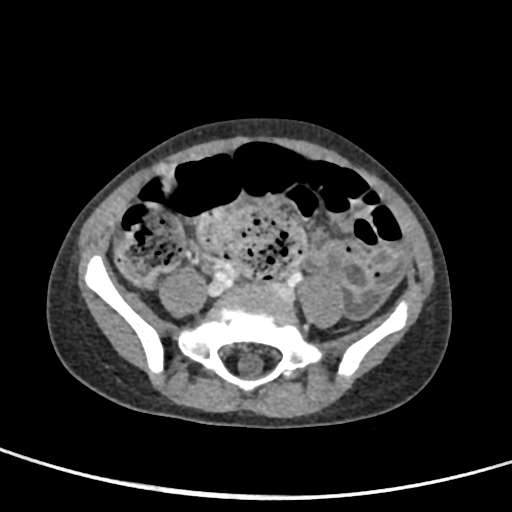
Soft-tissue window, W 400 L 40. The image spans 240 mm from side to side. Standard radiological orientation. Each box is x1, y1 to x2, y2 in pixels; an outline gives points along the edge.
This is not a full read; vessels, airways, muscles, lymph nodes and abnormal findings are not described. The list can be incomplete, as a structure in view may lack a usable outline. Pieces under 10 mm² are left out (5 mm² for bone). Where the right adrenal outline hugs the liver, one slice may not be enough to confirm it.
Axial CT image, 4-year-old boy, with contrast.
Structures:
- Small bowel: outline [311, 157, 344, 164, 359, 172, 392, 208, 403, 231, 406, 245, 403, 274, 380, 305, 362, 319, 355, 320, 345, 315, 338, 286, 328, 275, 304, 268, 315, 230, 322, 229, 338, 239, 349, 235, 342, 232, 323, 211, 305, 220, 288, 203, 272, 205, 263, 201, 282, 196, 297, 184, 317, 191, 320, 183, 309, 159]; area 25.0 cm²
- Large bowel: outline [249, 140, 270, 140, 288, 146, 301, 153, 313, 168, 317, 189, 298, 182, 284, 193, 259, 200, 290, 215, 302, 227, 307, 239, 307, 252, 300, 264, 277, 280, 246, 277, 200, 246, 196, 236, 200, 213, 179, 219, 185, 235, 182, 257, 173, 270, 157, 275, 153, 288, 142, 288, 126, 279, 114, 264, 113, 237, 125, 208, 138, 201, 135, 198, 137, 190, 154, 175, 161, 174, 165, 178, 166, 172, 178, 162, 217, 152, 231, 155, 236, 147]; area 43.5 cm²
- Bone: outline [94, 256, 101, 258, 107, 276, 121, 298, 156, 332, 162, 348, 162, 369, 160, 371, 155, 372, 150, 369, 142, 342, 133, 327, 117, 310, 87, 284, 85, 280, 87, 266]; outline [224, 309, 271, 317, 276, 327, 293, 326, 303, 341, 320, 353, 319, 358, 292, 369, 289, 374, 285, 373, 285, 369, 273, 379, 250, 389, 228, 381, 212, 368, 185, 354, 179, 344, 183, 332, 191, 332, 212, 321, 220, 322] with a hole [241, 341, 274, 346, 281, 351, 282, 359, 263, 378, 237, 378, 223, 365, 217, 350, 222, 345]; outline [402, 302, 406, 305, 406, 318, 403, 326, 395, 331, 388, 333, 377, 341, 364, 354, 356, 369, 351, 374, 345, 375, 339, 373, 340, 364, 347, 349, 378, 328, 389, 318]
- Body surface (skin): outline [240, 118, 300, 120, 341, 135, 392, 174, 430, 222, 447, 267, 451, 295, 450, 331, 437, 369, 428, 382, 400, 406, 372, 418, 324, 427, 264, 430, 211, 426, 151, 415, 119, 405, 80, 382, 59, 359, 47, 325, 48, 282, 62, 242, 81, 210, 118, 173, 160, 143, 196, 126]